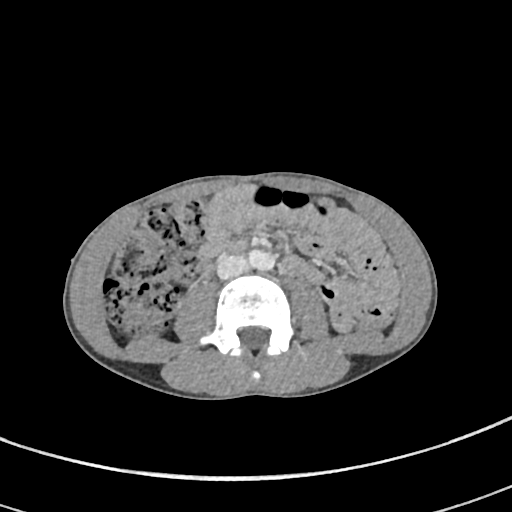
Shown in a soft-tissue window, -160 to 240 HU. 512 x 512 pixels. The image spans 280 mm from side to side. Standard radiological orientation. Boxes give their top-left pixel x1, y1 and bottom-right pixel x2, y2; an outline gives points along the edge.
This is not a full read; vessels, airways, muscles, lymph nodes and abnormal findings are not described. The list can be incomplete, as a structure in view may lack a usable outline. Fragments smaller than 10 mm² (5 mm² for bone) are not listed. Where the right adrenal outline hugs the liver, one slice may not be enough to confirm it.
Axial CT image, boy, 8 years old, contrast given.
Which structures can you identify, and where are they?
- Small intestine: outline [243, 183, 256, 184, 249, 198, 259, 207, 298, 210, 315, 198, 329, 196, 338, 207, 347, 208, 364, 219, 379, 235, 397, 268, 400, 281, 397, 309, 395, 311, 375, 302, 360, 314, 349, 332, 336, 331, 330, 321, 329, 306, 316, 288, 304, 277, 281, 276, 276, 266, 285, 252, 292, 251, 319, 271, 333, 278, 350, 280, 356, 272, 345, 252, 338, 249, 330, 260, 318, 259, 300, 250, 274, 225, 250, 233, 243, 253, 219, 256, 214, 261, 212, 272, 207, 275, 202, 267, 201, 246, 208, 231, 210, 201, 220, 190]
- Large intestine: outline [196, 197, 203, 201, 206, 217, 206, 233, 199, 250, 201, 273, 179, 303, 165, 334, 141, 339, 120, 335, 106, 320, 101, 293, 102, 279, 113, 254, 144, 211]; outline [259, 184, 307, 192, 311, 195, 312, 199, 307, 205, 294, 209, 286, 207, 261, 206, 256, 204, 251, 197, 254, 190]; outline [375, 304, 379, 304, 394, 313, 395, 315, 392, 322, 383, 329, 356, 331, 355, 327, 360, 317, 366, 310]
- Bones: outline [243, 276, 264, 278, 282, 291, 289, 307, 291, 327, 291, 336, 285, 350, 275, 354, 268, 351, 271, 331, 262, 325, 243, 325, 236, 330, 239, 341, 239, 352, 236, 355, 224, 353, 215, 344, 202, 341, 216, 328, 216, 314, 222, 290, 230, 282]
- Skin surface: outline [274, 172, 320, 176, 374, 196, 390, 206, 416, 233, 433, 266, 437, 299, 427, 330, 408, 351, 350, 383, 312, 395, 191, 399, 157, 391, 127, 379, 95, 361, 76, 342, 64, 314, 66, 276, 80, 245, 105, 218, 125, 204, 184, 180, 218, 174, 267, 175]